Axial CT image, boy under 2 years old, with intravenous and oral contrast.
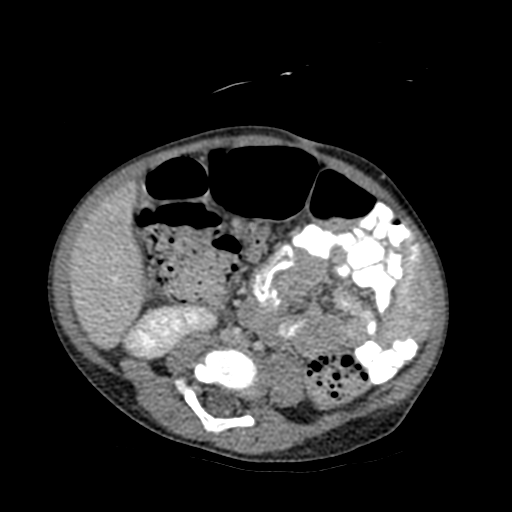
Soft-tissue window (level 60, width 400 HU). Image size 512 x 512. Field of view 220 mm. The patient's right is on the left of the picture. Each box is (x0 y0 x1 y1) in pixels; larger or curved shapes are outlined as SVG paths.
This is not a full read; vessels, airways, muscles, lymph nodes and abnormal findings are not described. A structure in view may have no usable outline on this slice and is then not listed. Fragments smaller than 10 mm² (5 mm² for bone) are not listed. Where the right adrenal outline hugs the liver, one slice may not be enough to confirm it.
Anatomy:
Liver: outline M129 180L136 188L129 210V229L142 299L137 314L118 342L103 348L84 330L74 308L70 287L71 256L76 240L95 208Z
Small intestine: outline M378 201L386 203L412 232L431 277L433 306L429 333L412 361L384 383L376 385L371 381L368 369L349 348L327 349L304 359L293 351L271 348L240 324L237 308L242 293L255 269L270 256L289 231L306 222L332 234L345 232L369 214Z
Large intestine: outline M246 145H286L307 150L319 165L338 170L377 199L367 214L344 231L332 233L307 220L293 225L237 286L223 312L216 313L200 304L181 303L148 292L144 287L142 253L130 225L132 207L141 198L143 176L160 162L175 156L200 157L214 148Z; outline M330 351H350L366 370L371 385L363 396L347 405L335 409H322L316 407L306 395L303 387V376L305 365L311 357Z
Right kidney: outline M180 305L204 308L216 316V323L207 329L192 330L174 348L156 358L136 357L125 350L124 337L142 316L155 309Z
Bones: outline M177 381H181L186 388L190 389L195 394L199 405L206 413L213 418L228 419L240 418L249 415L253 419V423L249 426L227 427L219 431L206 429L201 419L185 400L183 392L179 389L176 383Z; (195 350 255 388)
Skin surface: outline M242 126L284 130L344 150L373 165L389 179L417 218L435 249L443 271L447 325L441 352L431 374L393 430L336 455L303 461H248L165 437L126 414L91 383L64 347L50 312L48 269L54 247L78 203L99 181L127 162L167 144L212 130Z